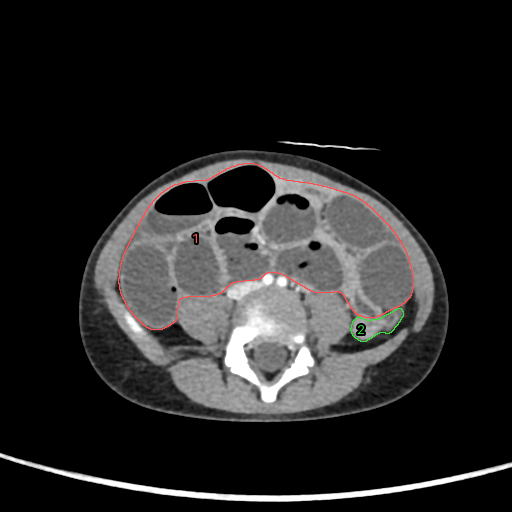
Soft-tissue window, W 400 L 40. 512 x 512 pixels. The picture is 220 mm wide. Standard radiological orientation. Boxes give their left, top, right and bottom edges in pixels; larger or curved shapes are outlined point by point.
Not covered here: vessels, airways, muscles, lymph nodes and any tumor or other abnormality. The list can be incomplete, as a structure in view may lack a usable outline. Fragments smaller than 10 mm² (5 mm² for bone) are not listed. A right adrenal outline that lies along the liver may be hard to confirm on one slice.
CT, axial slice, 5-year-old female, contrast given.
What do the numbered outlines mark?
1: small intestine
2: large intestine
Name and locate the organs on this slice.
Small intestine: outline (243, 163) (258, 164) (287, 180) (347, 192) (369, 205) (390, 226) (405, 248) (413, 275) (410, 297) (381, 315) (364, 317) (356, 314) (338, 291) (314, 292) (280, 273) (268, 272) (259, 279) (233, 282) (215, 295) (181, 298) (176, 320) (162, 329) (143, 325) (122, 298) (118, 278) (123, 254) (145, 211) (161, 192) (174, 184) (205, 180)
Large intestine: outline (397, 308) (402, 309) (403, 316) (391, 332) (380, 332) (366, 341) (360, 341) (352, 335) (350, 328) (352, 321) (356, 317) (358, 316) (367, 320) (377, 319)
Bones: left=126, top=315, right=140, bottom=331; outline (256, 309) (259, 312) (258, 315) (265, 322) (271, 321) (274, 326) (271, 333) (259, 333) (243, 345) (247, 364) (261, 385) (269, 387) (277, 383) (284, 372) (295, 361) (299, 351) (303, 347) (308, 350) (313, 360) (313, 364) (307, 367) (307, 373) (296, 376) (282, 385) (277, 390) (274, 400) (270, 402) (262, 399) (261, 389) (257, 384) (233, 373) (225, 363) (227, 347) (234, 330) (237, 327) (244, 326) (249, 321) (252, 312)
Skin surface: outline (273, 151) (304, 154) (346, 172) (386, 198) (420, 233) (439, 264) (447, 291) (447, 330) (434, 365) (412, 390) (386, 405) (325, 419) (216, 421) (165, 413) (129, 401) (96, 372) (80, 334) (81, 282) (96, 242) (132, 198) (179, 166) (217, 153)